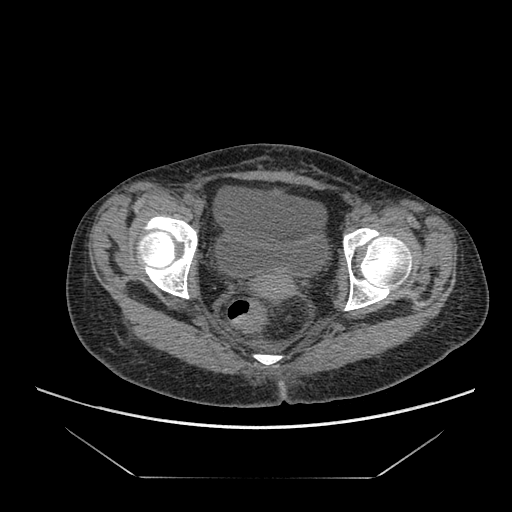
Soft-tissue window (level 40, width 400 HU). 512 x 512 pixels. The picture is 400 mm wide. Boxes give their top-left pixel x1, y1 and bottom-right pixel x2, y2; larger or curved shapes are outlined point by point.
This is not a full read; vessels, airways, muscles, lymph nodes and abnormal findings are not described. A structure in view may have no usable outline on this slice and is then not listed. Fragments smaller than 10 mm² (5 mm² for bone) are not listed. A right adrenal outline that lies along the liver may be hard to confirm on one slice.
Transverse CT slice, female, 15 years old.
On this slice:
Urinary bladder: outline [225, 233, 278, 245, 290, 244, 322, 234, 327, 241, 327, 254, 322, 268, 315, 275, 274, 269, 243, 277, 233, 277, 220, 268, 216, 256, 216, 242, 220, 235]. The rectum is at x1=225 y1=297 x2=270 y2=334. Uterus and cervix: x1=249 y1=272 x2=296 y2=302. The right femoral head is at x1=139 y1=232 x2=173 y2=266. The left femoral head is at x1=361 y1=237 x2=411 y2=287. Other bones at outline [157, 216, 181, 220, 195, 232, 197, 242, 185, 279, 187, 297, 174, 295, 162, 289, 152, 281, 146, 272, 148, 265, 162, 267, 173, 260, 176, 261, 180, 259, 185, 249, 185, 243, 178, 241, 172, 234, 169, 235, 154, 227, 147, 227, 149, 221]; x1=256 y1=354 x2=279 y2=363; outline [361, 228, 374, 230, 377, 232, 378, 236, 370, 243, 368, 241, 355, 247, 349, 262, 351, 273, 358, 281, 361, 281, 365, 278, 375, 286, 387, 288, 389, 292, 384, 298, 373, 303, 355, 309, 346, 309, 346, 304, 350, 296, 350, 271, 344, 252, 344, 238, 348, 234]. Skin surface: outline [245, 144, 288, 144, 323, 152, 414, 194, 458, 221, 475, 245, 487, 284, 487, 313, 477, 332, 437, 363, 397, 385, 369, 395, 326, 403, 214, 407, 167, 397, 114, 374, 83, 345, 68, 311, 68, 262, 80, 221, 95, 202, 137, 174].